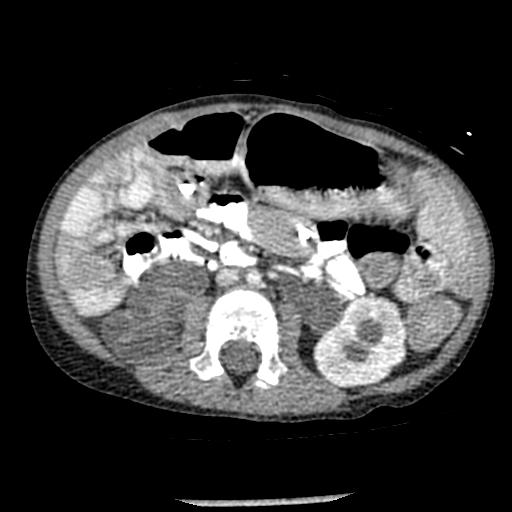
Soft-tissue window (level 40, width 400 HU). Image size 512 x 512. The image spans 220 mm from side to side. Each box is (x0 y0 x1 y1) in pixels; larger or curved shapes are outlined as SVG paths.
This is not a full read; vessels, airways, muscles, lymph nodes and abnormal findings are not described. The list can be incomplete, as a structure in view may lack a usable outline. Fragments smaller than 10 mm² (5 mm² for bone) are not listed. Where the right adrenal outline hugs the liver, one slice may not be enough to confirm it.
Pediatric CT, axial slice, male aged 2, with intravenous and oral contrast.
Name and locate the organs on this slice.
Small intestine: outline M133 144L140 146L157 164L201 172L222 188L239 190L250 198L295 214L318 219L360 215L405 226L439 257L449 289L410 303L389 291H368L348 299L326 283L274 267L272 264L276 262L296 264L247 244L259 258L254 265L228 264L211 269L189 259L164 261L145 270L138 279L139 285L111 311L78 317L66 305L55 277L54 247L58 228L79 183L109 157Z. Right kidney at outline M144 287L162 290L171 302L180 327V340L176 350L167 357L147 364H132L118 358L105 346L99 336V325L107 315L119 310L131 294Z. The large intestine is at outline M218 110H238L248 116L238 146L237 172L234 175L212 177L200 170L159 162L141 145L151 134L179 120Z; outline M440 295H446L458 300L465 307V313L455 329L439 346L428 353H420L410 346L404 316L405 308L413 303Z; outline M420 166L433 170L448 183L467 218L475 247L477 271L476 288L471 297L463 298L455 293L450 285L444 261L432 244L415 228L414 173Z. The stomach is at outline M270 109L303 115L331 130L379 146L403 160L412 175L408 215L397 218L376 211H359L318 217L275 205L254 195L240 171V149L251 119Z. The left kidney is at outline M367 295L387 298L399 308L407 337L406 355L380 379L351 386L336 385L318 370L313 348L341 320L356 299Z. Bones: outline M241 290L263 297L271 306L276 320V354L286 369L279 373L277 383L266 388L256 385L262 352L256 342L249 341L244 336L228 339L220 346L217 359L223 372L218 376L202 379L190 367V360L201 356L205 351L209 316L217 300L232 291Z. The skin surface is at outline M238 92L262 94L292 104L318 105L389 126L444 157L475 197L493 245L494 282L489 306L464 359L441 384L421 399L354 419L302 423H271L179 413L92 389L60 369L40 344L28 312L26 267L36 220L60 176L91 145L135 119L177 102Z.